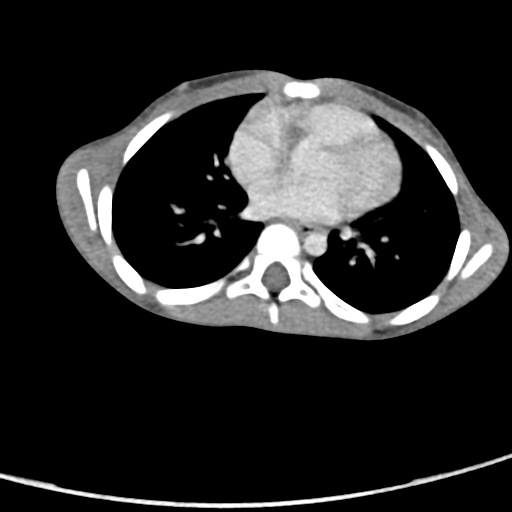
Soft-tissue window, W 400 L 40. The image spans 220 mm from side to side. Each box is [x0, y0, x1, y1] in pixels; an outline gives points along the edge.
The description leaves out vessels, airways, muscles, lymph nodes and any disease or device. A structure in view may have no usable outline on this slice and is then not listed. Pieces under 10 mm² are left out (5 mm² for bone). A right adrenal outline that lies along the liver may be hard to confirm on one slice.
CT, axial slice, female aged 3, with contrast.
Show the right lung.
Outline 250,94 258,98 237,122 227,150 221,157 216,151 211,154 213,167 221,170 222,178 227,182 233,181 244,192 245,202 236,211 218,202 215,207 220,212 219,216 203,217 201,229 191,237 172,244 177,248 201,246 208,238 208,230 214,238 221,240 221,228 226,223 242,222 260,225 253,244 228,271 200,285 171,287 146,277 127,259 114,234 112,204 122,173 139,150 165,126 201,106 with a hole 169,201 183,205 193,214 192,217 187,221 182,216 175,216 167,205.
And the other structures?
Right nipple region: [177, 82, 189, 92]
Heart: outline 304,102 348,106 379,127 395,149 400,166 399,186 390,199 352,219 324,224 283,215 263,206 248,194 236,179 230,162 238,130 245,121 264,110
Thymus: [248, 95, 283, 115]
Spinal canal: [264, 265, 287, 289]
Esophagus: [296, 222, 315, 235]
Left lung: outline 386,126 404,134 433,163 453,199 459,231 447,269 426,295 399,309 371,312 339,297 317,275 314,262 326,253 329,238 335,234 344,247 357,251 347,260 350,267 356,265 362,254 372,267 376,266 379,254 363,233 387,216 402,189 405,176 402,153 with a hole 384,232 390,237 387,246 378,242 378,237
Bones: [77, 169, 95, 229]; [98, 187, 111, 243]; outline 116,255 121,257 137,273 145,289 144,292 140,293 132,289 121,278 113,262 113,258; outline 165,114 170,115 137,150 126,161 124,161 124,154 133,138 149,123; outline 219,282 222,282 222,284 217,291 208,297 191,304 164,304 157,298 156,295 161,290 196,288; outline 278,225 288,228 297,240 297,251 293,254 293,257 299,263 301,280 319,297 319,303 315,306 311,306 299,298 290,298 283,301 279,298 282,290 291,283 291,280 288,270 278,260 268,264 260,278 268,295 266,298 254,293 244,293 233,297 229,297 227,294 227,289 231,285 251,274 256,256 259,254 258,242 262,233 269,226; [269, 305, 277, 323]; [284, 82, 319, 97]; outline 304,266 309,267 321,283 334,295 362,313 367,318 367,321 355,322 341,318 333,313 326,305 318,290 304,276 302,271; outline 434,295 437,296 437,301 427,313 407,323 396,324 391,322 394,318 410,306; outline 427,146 433,148 445,160 453,172 457,184 457,190 455,193 448,186 431,157 426,147; [448, 230, 470, 279]; [462, 244, 491, 277]
Skin surface: outline 241,70 351,80 416,109 438,130 470,184 510,234 510,262 481,294 456,311 420,329 381,339 321,337 187,323 158,315 122,295 89,265 65,230 56,199 56,183 62,165 81,146 119,129 172,88 197,78